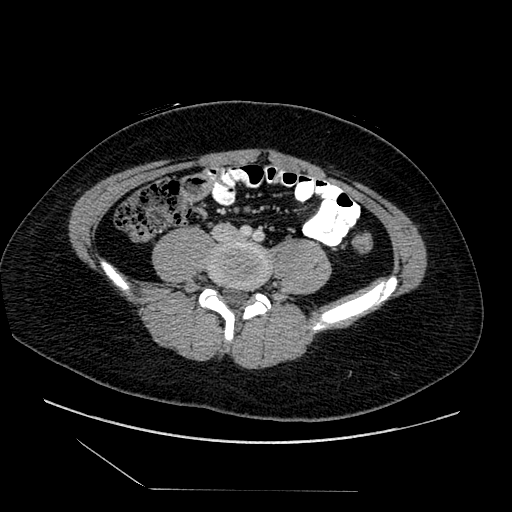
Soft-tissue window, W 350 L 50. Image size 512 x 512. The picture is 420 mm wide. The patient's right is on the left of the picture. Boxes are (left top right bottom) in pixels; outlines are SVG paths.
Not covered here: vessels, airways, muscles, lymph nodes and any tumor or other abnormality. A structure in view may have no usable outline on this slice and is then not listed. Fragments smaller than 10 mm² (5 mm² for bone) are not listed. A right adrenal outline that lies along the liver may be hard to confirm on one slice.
Axial CT, boy, 15 years old, with intravenous and oral contrast.
Structures:
[{"structure": "large intestine", "location": ["outline M171 174L179 176V198L194 205L187 225L170 228L142 243H136L124 232L114 229L113 211L121 199L145 184Z", "(350 229 373 256)"]},
{"structure": "small intestine", "location": ["outline M246 163L268 164L331 182L361 205L360 216L338 244L328 247L302 233L303 224L319 207L320 198L315 195L307 201H301L294 196L295 188L292 186L283 188L276 183L267 184L263 181L254 188L238 184L229 205L219 203L210 194L197 202L187 201L180 195L182 178L188 174L208 167Z"]},
{"structure": "bones", "location": ["outline M103 263L107 264L112 268L125 283L127 286L126 288H123L118 285L109 276L104 268Z", "outline M206 289L213 290L215 292L216 297L233 314V333L230 339H227L225 336L226 320L222 315L214 309L202 306L199 301L200 295Z", "outline M257 294L263 295L269 301L270 306H267L266 310L262 314L259 313L249 318H245L243 316L245 309L247 306L252 305L257 301L255 297Z", "(314 324 323 329)", "outline M393 277L396 281L395 287L385 299L376 302L361 312L351 315L344 319H340L334 322H327L322 319V315L329 310L367 293L381 283L385 284L389 279Z"]},
{"structure": "skin surface", "location": ["outline M221 100L293 104L351 120L388 140L428 178L465 240L483 302L479 340L471 356L458 369L400 403L360 417L328 423L260 421L115 391L45 359L15 337L1 290V252L46 191L94 146L142 115L165 106Z"]}]